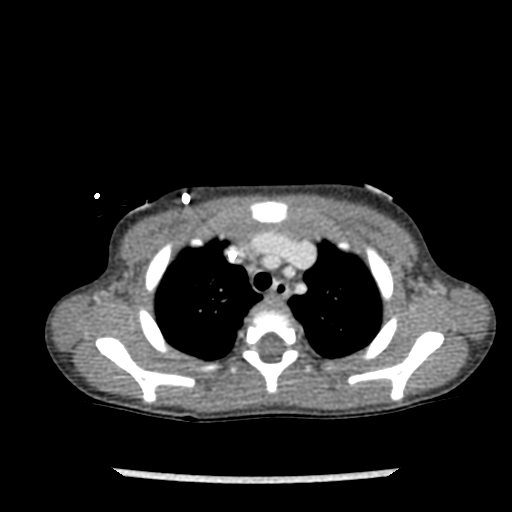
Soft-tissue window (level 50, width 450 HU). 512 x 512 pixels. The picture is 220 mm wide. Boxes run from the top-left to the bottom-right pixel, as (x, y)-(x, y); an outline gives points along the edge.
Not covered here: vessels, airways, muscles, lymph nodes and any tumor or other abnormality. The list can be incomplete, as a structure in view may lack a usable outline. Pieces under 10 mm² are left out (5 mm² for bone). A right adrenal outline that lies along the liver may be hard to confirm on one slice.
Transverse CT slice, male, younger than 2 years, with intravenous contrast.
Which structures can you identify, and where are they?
Right lung: outline (214, 240) (223, 244) (221, 253) (224, 259) (229, 264) (240, 266) (250, 283) (260, 273) (267, 274) (271, 282) (266, 288) (256, 290) (260, 297) (242, 318) (228, 351) (220, 357) (206, 359) (182, 351) (165, 338) (157, 319) (156, 295) (168, 268) (184, 250) (202, 248). The spinal canal is at (259, 336)-(283, 360). Esophagus at (271, 280)-(289, 300). Left lung at outline (324, 242) (362, 263) (380, 301) (380, 322) (373, 337) (362, 347) (335, 357) (323, 355) (313, 347) (289, 303) (292, 297) (307, 292) (304, 275) (317, 261) (319, 247). The bones are at outline (103, 337) (112, 337) (118, 340) (135, 364) (143, 370) (191, 378) (194, 381) (193, 385) (189, 387) (160, 384) (154, 390) (155, 398) (152, 401) (146, 401) (143, 397) (140, 385) (133, 376) (98, 349) (95, 343) (96, 340); outline (141, 310) (145, 310) (151, 316) (156, 324) (163, 339) (166, 348) (165, 351) (162, 352) (156, 349) (145, 336) (139, 319) (139, 313); outline (167, 245) (170, 246) (169, 259) (156, 284) (152, 289) (149, 290) (146, 287) (146, 274) (148, 268) (154, 257) (160, 250); outline (252, 349) (258, 354) (259, 359) (267, 364) (276, 364) (280, 362) (282, 360) (283, 354) (288, 350) (294, 350) (297, 352) (297, 356) (295, 359) (286, 366) (278, 375) (276, 380) (277, 385) (275, 391) (270, 392) (267, 389) (266, 380) (264, 376) (255, 366) (252, 365) (243, 356) (243, 353) (245, 351); (246, 311)-(295, 344); (251, 201)-(287, 222); outline (427, 331) (439, 332) (443, 336) (443, 341) (439, 347) (410, 374) (400, 398) (392, 398) (392, 381) (387, 378) (362, 380) (353, 384) (348, 381) (351, 376) (391, 367) (401, 363) (407, 357) (416, 340); outline (392, 318) (395, 318) (396, 320) (396, 329) (388, 344) (374, 357) (366, 358) (365, 355) (370, 345) (382, 328); outline (368, 249) (373, 250) (385, 263) (390, 271) (393, 283) (392, 293) (388, 298) (386, 298) (383, 295) (378, 282) (372, 272) (368, 259). The skin surface is at outline (308, 183) (363, 185) (384, 192) (411, 218) (436, 261) (484, 295) (493, 311) (493, 338) (481, 362) (460, 384) (430, 402) (380, 415) (207, 422) (160, 418) (110, 407) (79, 390) (61, 372) (46, 342) (49, 315) (65, 295) (101, 271) (112, 234) (127, 213) (164, 194) (187, 187).